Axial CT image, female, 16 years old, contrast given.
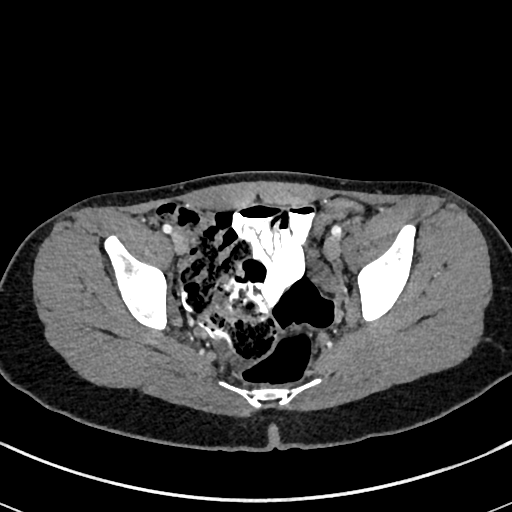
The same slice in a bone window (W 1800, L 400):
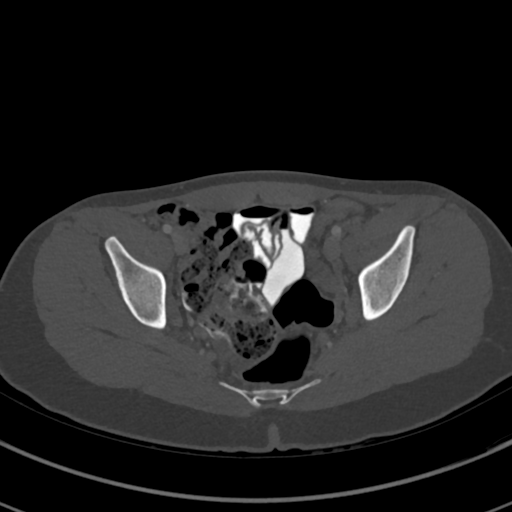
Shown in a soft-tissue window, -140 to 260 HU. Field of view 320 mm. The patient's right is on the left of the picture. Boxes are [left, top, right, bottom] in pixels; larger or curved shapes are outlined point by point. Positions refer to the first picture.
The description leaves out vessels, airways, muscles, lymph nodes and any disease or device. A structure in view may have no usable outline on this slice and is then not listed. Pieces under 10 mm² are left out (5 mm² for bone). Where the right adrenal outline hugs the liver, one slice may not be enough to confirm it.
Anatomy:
[{"structure": "large bowel", "location": ["[154, 201, 202, 233]", "outline 333,197 352,199 365,208 365,212 359,217 348,217 341,221 334,219 325,227 319,241 318,257 329,266 331,274 322,277 318,285 323,292 335,295 335,321 327,331 305,327 300,331 281,335 272,316 272,309 284,290 304,275 303,245 320,201"], "area": "area 22.8 cm²"},
{"structure": "small bowel", "location": ["outline 254,202 276,206 312,204 315,210 301,247 303,275 280,293 270,310 277,327 275,342 262,356 244,367 234,368 218,361 210,335 184,308 177,263 190,248 190,236 198,232 205,211 233,210"], "area": "area 59.5 cm²"},
{"structure": "rectum", "location": ["outline 303,331 313,342 314,355 309,372 301,383 289,387 253,388 241,382 239,379 240,371 265,355 282,336"], "area": "area 11.2 cm²"},
{"structure": "gonad", "location": ["[320, 276, 338, 292]"], "area": "area 1.0 cm²"},
{"structure": "bone", "location": ["outline 111,235 114,235 138,261 157,268 163,274 166,282 166,324 162,329 152,328 139,322 123,300 114,268 104,246 105,241", "outline 316,379 319,379 320,381 298,392 285,404 280,403 282,399 281,397 272,398 271,396 274,395 272,393 267,393 265,395 268,399 257,400 260,404 258,407 252,405 241,394 220,384 220,382 224,382 230,386 246,390 249,393 253,390 260,389 286,389 289,391 286,394 289,397 292,394 291,391 293,389 303,386", "outline 405,225 412,225 415,228 411,263 406,282 392,306 378,318 368,321 362,315 358,275 365,266 389,249"]},
{"structure": "body surface (skin)", "location": ["outline 249,170 304,172 352,180 427,182 459,195 479,209 511,245 510,377 443,417 402,433 329,449 262,453 171,447 101,431 47,409 1,378 1,272 34,229 73,204 99,194 153,188 203,176"]}]